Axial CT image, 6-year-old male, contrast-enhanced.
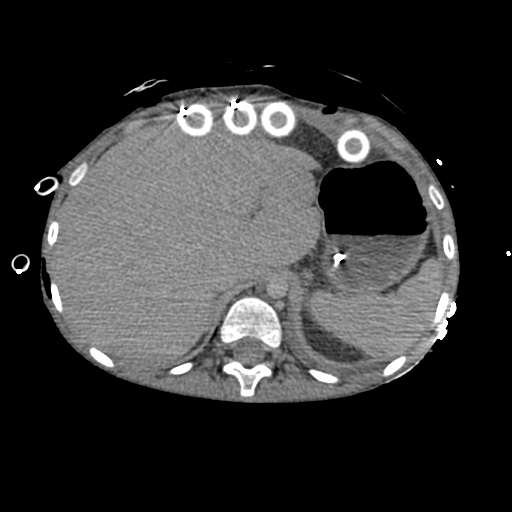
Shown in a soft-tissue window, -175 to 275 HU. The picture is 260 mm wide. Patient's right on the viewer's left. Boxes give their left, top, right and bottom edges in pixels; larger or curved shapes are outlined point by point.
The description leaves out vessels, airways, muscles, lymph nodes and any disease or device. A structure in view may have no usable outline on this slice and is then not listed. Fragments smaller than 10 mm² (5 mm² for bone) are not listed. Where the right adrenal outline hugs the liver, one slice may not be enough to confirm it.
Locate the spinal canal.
At left=233, top=337, right=265, bottom=364.
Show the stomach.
Outline (375, 158) (398, 161) (413, 176) (427, 207) (428, 233) (417, 260) (399, 279) (373, 292) (345, 292) (337, 288) (320, 267) (325, 239) (316, 199) (317, 188) (322, 173) (328, 168) (362, 164); 31.5 cm².
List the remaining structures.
Liver: outline (166, 123) (177, 126) (194, 139) (228, 137) (269, 141) (312, 156) (321, 166) (313, 175) (315, 192) (312, 201) (319, 215) (319, 230) (312, 250) (304, 258) (239, 281) (216, 294) (208, 306) (195, 343) (185, 353) (160, 366) (136, 366) (117, 360) (73, 324) (64, 308) (56, 280) (54, 248) (70, 195) (106, 151) (136, 132); 114.3 cm²
Spleen: outline (429, 257) (435, 259) (439, 269) (437, 302) (420, 334) (401, 349) (370, 355) (323, 327) (310, 312) (310, 299) (317, 292) (350, 297) (392, 293); 17.6 cm²
Right adrenal gland: left=204, top=311, right=214, bottom=331
Bones: left=48, top=222, right=58, bottom=244; left=51, top=284, right=61, bottom=311; left=70, top=164, right=86, bottom=185; left=90, top=348, right=112, bottom=366; left=171, top=363, right=191, bottom=374; left=222, top=298, right=279, bottom=347; outline (234, 361) (238, 362) (245, 369) (251, 369) (257, 365) (262, 364) (270, 370) (270, 374) (262, 376) (257, 381) (253, 388) (253, 393) (251, 395) (244, 396) (240, 392) (242, 387) (238, 378) (235, 375) (226, 372) (223, 368) (226, 364); left=310, top=370, right=336, bottom=382; left=384, top=356, right=405, bottom=375; left=428, top=186, right=443, bottom=208; left=434, top=293, right=448, bottom=322; left=443, top=235, right=454, bottom=258
Skin surface: outline (244, 84) (263, 84) (323, 106) (359, 110) (382, 118) (417, 149) (443, 188) (453, 215) (459, 256) (455, 307) (438, 341) (416, 365) (396, 379) (353, 395) (307, 402) (247, 403) (190, 397) (131, 383) (100, 369) (67, 342) (54, 322) (46, 303) (41, 243) (50, 187) (57, 173) (103, 130) (169, 93)